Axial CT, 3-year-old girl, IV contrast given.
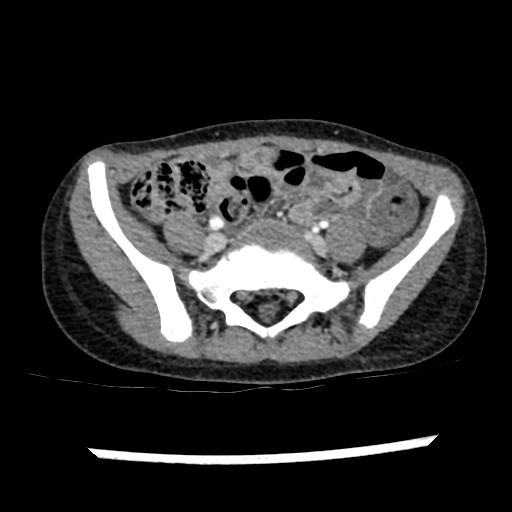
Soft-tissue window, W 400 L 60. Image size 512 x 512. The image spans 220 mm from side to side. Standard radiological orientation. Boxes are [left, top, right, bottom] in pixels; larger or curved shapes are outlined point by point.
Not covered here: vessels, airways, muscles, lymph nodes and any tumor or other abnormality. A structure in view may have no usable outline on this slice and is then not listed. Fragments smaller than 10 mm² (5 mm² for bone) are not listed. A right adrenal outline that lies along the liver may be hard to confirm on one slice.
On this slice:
Small intestine: outline 261,146 275,151 269,166 277,174 303,168 311,153 349,148 359,149 381,161 385,165 383,187 370,205 372,220 383,230 381,242 372,243 355,225 342,218 324,217 303,224 292,221 289,218 290,208 305,200 307,195 302,191 279,194 272,179 262,172 230,173 224,190 212,204 213,167; [385, 192, 408, 226]
Large intestine: outline 181,157 195,157 208,164 212,175 209,205 202,213 179,213 153,222 133,205 132,181 153,164; [216, 174, 272, 224]; [272, 148, 306, 172]
Bones: outline 98,161 104,165 110,205 122,233 140,253 166,265 171,270 175,290 191,323 191,334 183,341 170,341 161,332 160,313 150,289 94,211 87,170 91,164; outline 246,245 256,245 272,253 281,250 292,252 327,280 345,282 349,289 347,295 333,307 312,311 302,321 273,336 262,336 241,325 230,325 221,309 210,307 198,296 188,277 192,271 210,270 222,258 227,259 229,253 with a hole 266,287 297,289 305,297 280,322 269,328 257,324 229,300 234,290; outline 440,195 446,196 450,201 454,213 454,222 395,286 384,304 377,323 371,327 360,323 360,318 365,309 366,286 371,280 402,260 418,244 428,228
Skin surface: outline 278,118 324,120 349,126 441,156 462,172 481,213 486,270 476,309 458,337 440,353 410,366 269,387 190,382 133,373 106,365 74,345 49,311 42,288 40,261 41,232 48,205 72,166 91,150 113,142 156,138 223,122